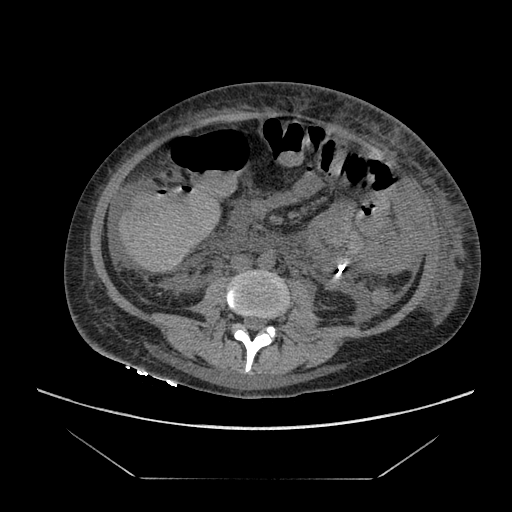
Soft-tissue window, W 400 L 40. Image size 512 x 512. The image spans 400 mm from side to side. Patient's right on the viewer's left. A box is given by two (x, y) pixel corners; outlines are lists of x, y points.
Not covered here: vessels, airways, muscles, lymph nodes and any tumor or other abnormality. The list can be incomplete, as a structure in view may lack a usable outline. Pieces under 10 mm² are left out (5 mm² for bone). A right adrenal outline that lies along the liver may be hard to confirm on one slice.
CT, axial slice, 15-year-old female.
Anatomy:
Small bowel: outline (267, 116) (323, 125) (393, 167) (410, 186) (425, 216) (428, 237) (420, 256) (404, 270) (392, 275) (369, 275) (342, 281) (330, 281) (321, 275) (308, 259) (301, 237) (307, 220) (330, 204) (338, 187) (335, 184) (326, 185) (314, 196) (269, 215) (254, 217) (250, 211) (252, 198) (287, 188) (305, 170) (303, 165) (282, 167) (272, 160) (258, 131) (259, 121)
Large bowel: outline (224, 126) (239, 127) (247, 132) (251, 157) (236, 175) (237, 189) (221, 201) (222, 212) (217, 225) (201, 244) (171, 269) (163, 273) (143, 269) (127, 254) (118, 235) (118, 221) (127, 203) (135, 193) (148, 186) (184, 184) (189, 180) (168, 159) (167, 147) (171, 138); (371, 286)-(393, 307)
Right kidney: (166, 273)-(202, 293)
Bone: (228, 291)-(233, 305); outline (269, 327) (273, 329) (273, 335) (271, 337) (270, 342) (262, 346) (255, 353) (251, 362) (251, 366) (247, 370) (246, 347) (241, 340) (237, 339) (234, 336) (235, 333) (238, 330) (241, 330) (251, 340) (253, 340) (257, 336) (264, 334)
Body surface (skin): outline (249, 82) (310, 84) (363, 100) (404, 124) (439, 159) (469, 207) (480, 256) (479, 283) (471, 309) (445, 343) (396, 369) (346, 387) (294, 397) (241, 399) (148, 377) (99, 353) (81, 336) (66, 299) (64, 258) (72, 218) (88, 182) (120, 143) (159, 113) (202, 92)